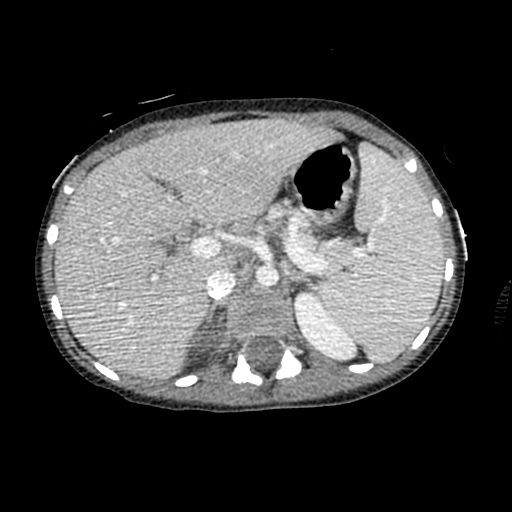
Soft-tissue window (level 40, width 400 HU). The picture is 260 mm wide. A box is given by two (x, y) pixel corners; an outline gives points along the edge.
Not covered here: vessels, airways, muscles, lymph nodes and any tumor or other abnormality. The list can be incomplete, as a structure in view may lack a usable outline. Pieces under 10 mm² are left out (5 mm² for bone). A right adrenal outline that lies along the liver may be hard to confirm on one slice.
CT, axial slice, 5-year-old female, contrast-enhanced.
On this slice:
| Organ or tissue | Where |
|---|---|
| Spinal canal | (246, 336)-(281, 369) |
| Liver | outline (264, 119) (318, 124) (340, 135) (301, 153) (290, 164) (279, 187) (259, 215) (201, 237) (198, 243) (201, 254) (229, 255) (231, 260) (228, 265) (212, 272) (203, 283) (208, 310) (174, 375) (145, 377) (120, 371) (102, 362) (84, 347) (72, 331) (56, 284) (57, 241) (66, 211) (78, 188) (99, 164) (150, 140) (205, 126) |
| Spleen | outline (362, 141) (387, 153) (412, 177) (431, 208) (442, 245) (441, 282) (433, 310) (408, 345) (387, 361) (370, 358) (314, 288) (334, 275) (355, 268) (367, 255) (366, 242) (354, 224) (361, 183) (359, 145) |
| Stomach | outline (338, 139) (344, 139) (355, 154) (358, 166) (357, 181) (342, 217) (329, 227) (318, 228) (308, 222) (290, 199) (286, 178) (292, 166) (304, 153) |
| Pancreas | outline (300, 232) (308, 233) (316, 241) (321, 243) (348, 244) (353, 250) (353, 262) (343, 269) (330, 272) (328, 260) (322, 254) (312, 251) (306, 247) (301, 241) (299, 235) |
| Right adrenal gland | outline (214, 300) (222, 302) (226, 308) (227, 324) (222, 344) (217, 343) (217, 333) (214, 327) (202, 337) (199, 333) (212, 309) |
| Left adrenal gland | (288, 271)-(307, 290) |
| Left kidney | outline (302, 289) (312, 292) (327, 312) (353, 340) (357, 346) (357, 353) (352, 359) (348, 361) (332, 359) (316, 349) (303, 335) (296, 320) (294, 309) (295, 295) |
| Bones | (47, 225)-(58, 243); (51, 296)-(62, 318); (65, 188)-(70, 192); (95, 363)-(117, 379); (176, 375)-(196, 386); outline (241, 355) (243, 356) (246, 363) (249, 366) (249, 371) (252, 374) (261, 378) (259, 384) (251, 383) (248, 381) (237, 383) (233, 380) (232, 375) (238, 364) (238, 357); (276, 351)-(300, 378); (350, 363)-(372, 373); (404, 159)-(416, 172); (412, 327)-(428, 348); (432, 199)-(442, 216); (445, 259)-(453, 280) |
| Skin surface | outline (286, 96) (323, 98) (356, 106) (400, 134) (433, 169) (461, 221) (467, 250) (461, 298) (443, 340) (418, 369) (398, 383) (362, 399) (324, 407) (270, 408) (233, 413) (164, 409) (130, 401) (83, 377) (56, 346) (36, 289) (34, 262) (38, 233) (58, 175) (75, 156) (101, 136) (154, 108) (198, 100) (276, 99) |